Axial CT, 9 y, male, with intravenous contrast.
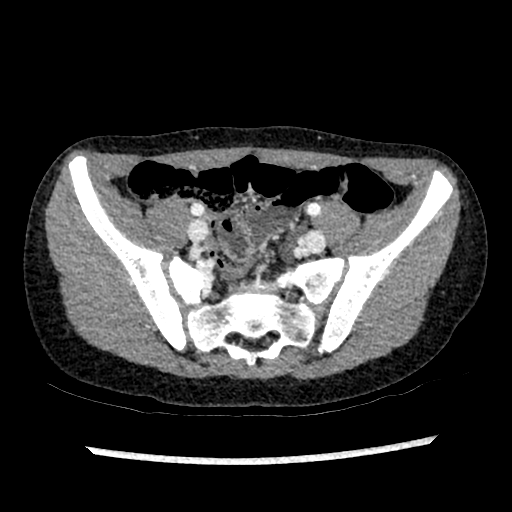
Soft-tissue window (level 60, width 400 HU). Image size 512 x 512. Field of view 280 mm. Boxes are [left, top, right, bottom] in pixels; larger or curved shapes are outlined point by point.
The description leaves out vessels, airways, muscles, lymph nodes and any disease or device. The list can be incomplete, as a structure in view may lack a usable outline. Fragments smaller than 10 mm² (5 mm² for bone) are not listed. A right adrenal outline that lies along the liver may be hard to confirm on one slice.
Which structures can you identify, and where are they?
Small intestine: outline 251,153 264,162 289,168 317,169 334,165 340,185 334,196 305,203 289,228 274,233 260,248 250,272 236,279 227,278 219,273 206,252 205,239 211,232 208,217 210,214 224,216 234,209 238,194 231,164
Large intestine: outline 143,159 154,159 193,170 228,165 236,202 229,212 215,214 194,201 140,201 128,193 125,179 130,169; outline 300,222 304,222 308,227 306,231 295,240 295,244 292,248 293,261 291,263 286,263 280,259 278,254 278,247 285,236; [338, 160, 395, 215]
Bones: outline 76,156 86,159 92,187 113,226 137,246 162,255 160,265 169,293 178,305 186,337 185,345 181,349 174,347 162,334 125,266 97,234 82,211 68,166; [169, 256, 199, 303]; outline 244,293 274,295 286,305 306,305 314,317 313,333 306,345 286,344 276,357 270,359 257,355 252,364 243,357 233,358 223,345 217,345 208,351 199,349 189,333 188,314 203,306 217,306 234,294 with a hole 270,329 280,333 279,340 267,350 256,354 223,341 223,337 230,331 256,337; outline 328,258 341,258 344,261 344,265 340,278 334,283 327,296 320,303 316,304 311,302 306,297 304,290 298,285 288,283 282,287 278,284 277,280 282,275 294,274 302,265 308,262; outline 434,171 441,173 450,183 452,191 449,197 391,261 386,268 387,272 370,292 351,329 339,345 331,351 324,349 320,352 318,349 322,343 330,308 349,269 348,258 378,252 401,234 422,204
Skin surface: outline 214,126 295,126 376,142 415,144 443,153 462,170 477,196 485,223 485,276 473,307 428,363 385,389 338,403 305,408 228,409 178,407 123,395 77,381 55,366 42,349 32,326 23,279 28,215 36,189 47,169 65,149 86,138 145,136